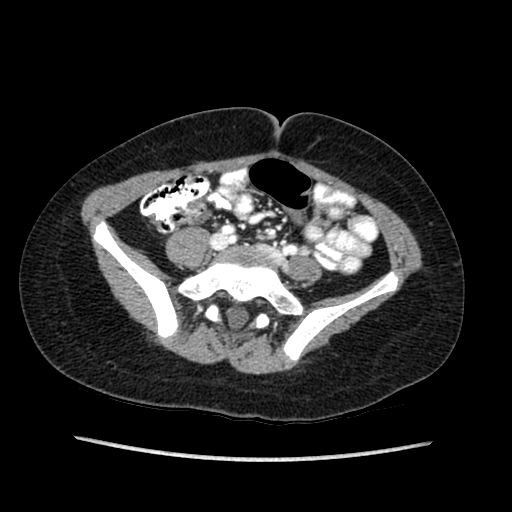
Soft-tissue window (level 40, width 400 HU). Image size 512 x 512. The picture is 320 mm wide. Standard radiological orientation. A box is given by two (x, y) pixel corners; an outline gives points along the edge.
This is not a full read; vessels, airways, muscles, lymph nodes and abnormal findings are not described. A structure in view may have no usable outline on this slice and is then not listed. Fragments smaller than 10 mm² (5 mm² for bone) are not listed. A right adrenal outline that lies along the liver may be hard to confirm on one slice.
Axial CT image, female, 10 years old, with intravenous and oral contrast.
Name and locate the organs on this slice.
Large intestine: outline (186, 173) (198, 173) (208, 180) (209, 188) (203, 195) (203, 200) (209, 211) (209, 217) (202, 223) (183, 223) (173, 231) (160, 232) (141, 213) (140, 200) (148, 192); outline (270, 156) (280, 157) (293, 163) (311, 178) (311, 190) (305, 219) (301, 223) (295, 223) (277, 201) (256, 189) (249, 181) (248, 168) (250, 165) (260, 158). Small intestine: outline (243, 167) (246, 169) (246, 190) (251, 194) (254, 204) (252, 210) (254, 212) (270, 210) (276, 214) (275, 216) (264, 217) (257, 223) (252, 224) (239, 219) (229, 209) (215, 207) (207, 200) (206, 195) (216, 187) (221, 174); outline (317, 182) (354, 194) (356, 200) (351, 210) (369, 216) (377, 223) (379, 231) (371, 242) (371, 253) (362, 260) (360, 268) (355, 272) (333, 272) (326, 269) (311, 254) (310, 247) (304, 240) (304, 230) (313, 216) (313, 190). Bones at outline (102, 222) (107, 227) (107, 230) (118, 247) (134, 263) (164, 284) (177, 321) (177, 327) (171, 335) (164, 337) (158, 333) (155, 311) (142, 287) (128, 271) (94, 239) (96, 227); outline (217, 263) (236, 264) (244, 268) (260, 266) (272, 270) (280, 283) (298, 301) (302, 309) (301, 313) (283, 313) (261, 295) (239, 300) (226, 289) (221, 288) (207, 297) (193, 299) (178, 289) (187, 279); (206, 306)-(217, 320); (256, 314)-(268, 327); outline (391, 272) (397, 278) (397, 284) (393, 290) (376, 295) (349, 308) (334, 318) (304, 346) (295, 360) (291, 359) (286, 354) (284, 351) (286, 342) (308, 314) (320, 308) (344, 304) (358, 298) (369, 291). Skin surface: outline (239, 106) (256, 108) (280, 118) (311, 112) (348, 122) (393, 148) (425, 181) (453, 231) (464, 278) (463, 316) (457, 340) (446, 359) (428, 376) (379, 403) (326, 421) (236, 420) (202, 411) (143, 407) (105, 397) (62, 374) (38, 349) (22, 312) (18, 276) (28, 235) (50, 199) (87, 164) (154, 126) (195, 112).